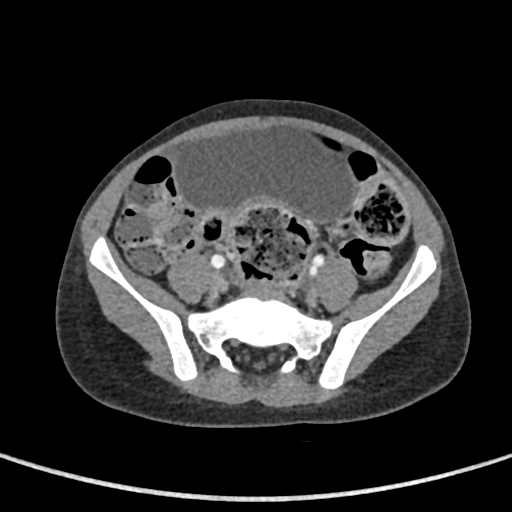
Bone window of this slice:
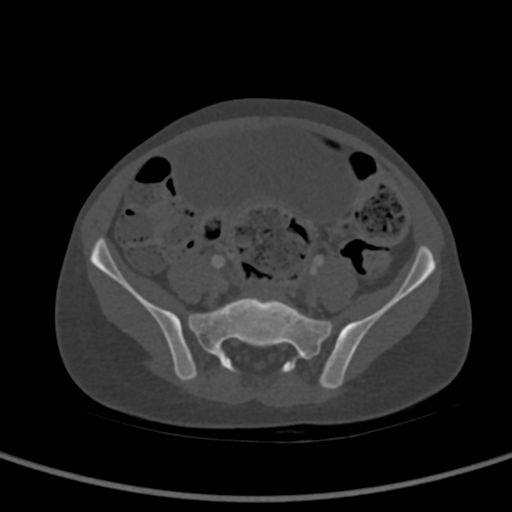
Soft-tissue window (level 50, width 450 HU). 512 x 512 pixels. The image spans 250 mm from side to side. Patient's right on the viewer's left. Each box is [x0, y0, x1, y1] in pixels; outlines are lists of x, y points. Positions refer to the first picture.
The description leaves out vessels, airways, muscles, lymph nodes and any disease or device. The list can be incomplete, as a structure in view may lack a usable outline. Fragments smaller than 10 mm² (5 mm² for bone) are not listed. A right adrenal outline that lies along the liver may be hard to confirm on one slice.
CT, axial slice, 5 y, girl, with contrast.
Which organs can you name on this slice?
Large intestine, urinary bladder and rectum.
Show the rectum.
Outline 259,202 276,204 297,214 313,234 315,244 309,253 305,273 295,286 254,287 243,285 236,278 236,259 229,241 228,227 237,213; about 14.2 cm² on this slice.
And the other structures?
- Large intestine: outline 152,154 168,157 177,193 198,219 208,213 226,214 229,218 220,242 203,239 197,248 178,255 159,271 147,274 139,272 127,261 114,237 114,226 133,173; outline 317,134 370,154 405,197 409,225 403,237 391,247 390,265 381,277 360,277 337,254 338,246 351,236 341,233 336,226 352,211 357,183 345,157 322,143; about 33.3 cm² on this slice
- Urinary bladder: outline 268,124 288,126 344,160 353,178 355,192 350,206 342,215 328,221 316,221 266,199 228,210 204,212 191,208 183,200 176,184 174,160 185,143 210,134; about 31.1 cm² on this slice
- Skeleton: outline 100,237 104,239 109,253 124,279 150,303 169,310 178,317 183,338 195,366 195,377 182,380 176,375 168,343 155,318 121,284 90,261 92,248; outline 247,297 263,302 277,300 304,316 328,321 332,325 331,331 320,343 319,351 308,359 299,357 295,347 287,342 262,346 228,337 220,346 235,370 230,371 222,366 216,355 201,345 188,325 188,318 191,314 208,313; [281, 358, 295, 372]; outline 422,245 426,246 433,255 434,270 417,287 386,310 371,325 355,349 341,384 334,388 323,387 320,384 320,376 334,348 340,330 350,322 360,320 374,313 395,295 412,267 418,249
- Outer skin contour: outline 238,99 299,100 343,112 392,148 433,195 453,236 471,319 465,358 454,377 441,389 397,412 353,423 198,428 169,425 119,411 91,397 73,379 58,345 56,294 70,237 85,202 117,163 160,130 202,108